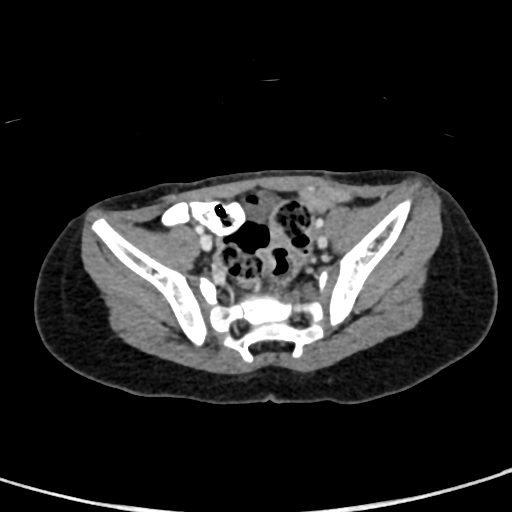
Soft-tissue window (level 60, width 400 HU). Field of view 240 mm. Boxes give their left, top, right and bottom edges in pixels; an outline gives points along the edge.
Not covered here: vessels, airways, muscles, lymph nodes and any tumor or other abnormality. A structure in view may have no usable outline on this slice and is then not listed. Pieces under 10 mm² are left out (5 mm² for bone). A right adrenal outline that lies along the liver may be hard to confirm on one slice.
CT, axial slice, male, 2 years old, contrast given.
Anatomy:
The small intestine is at outline (251, 188) (268, 190) (282, 197) (273, 205) (265, 221) (247, 216) (235, 229) (224, 234) (214, 233) (203, 225) (191, 221) (180, 222) (172, 226) (165, 226) (162, 223) (161, 218) (164, 212) (177, 203) (183, 201) (236, 201); 6.6 cm². The large intestine is at outline (322, 185) (348, 192) (354, 198) (328, 209) (315, 219) (313, 253) (293, 281) (279, 286) (267, 279) (248, 289) (232, 283) (212, 258) (216, 248) (215, 236) (231, 234) (247, 218) (267, 222) (282, 200) (296, 196) (300, 190) (312, 191); 16.0 cm². The bones are at outline (100, 219) (104, 220) (134, 247) (182, 275) (197, 302) (205, 326) (205, 336) (200, 343) (195, 343) (183, 330) (165, 296) (152, 283) (121, 261) (97, 234) (93, 225); outline (202, 279) (208, 280) (213, 285) (215, 304) (221, 308) (230, 308) (253, 298) (272, 298) (288, 305) (291, 309) (284, 323) (296, 330) (308, 329) (316, 322) (309, 313) (298, 310) (298, 307) (316, 302) (321, 308) (321, 317) (317, 324) (322, 334) (306, 343) (298, 356) (294, 355) (295, 344) (292, 341) (260, 339) (249, 345) (251, 359) (248, 361) (225, 341) (227, 338) (238, 341) (250, 333) (255, 326) (245, 318) (239, 317) (231, 321) (226, 330) (216, 330) (210, 320) (213, 306) (206, 300) (200, 289); left=320, top=274, right=326, bottom=285; outline (403, 202) (407, 202) (409, 208) (397, 238) (368, 274) (347, 315) (338, 323) (332, 323) (330, 302) (342, 259) (394, 208). The skin surface is at outline (286, 168) (316, 171) (408, 170) (430, 178) (446, 190) (481, 237) (495, 272) (497, 305) (489, 330) (481, 342) (420, 383) (361, 403) (320, 400) (313, 403) (224, 405) (176, 397) (148, 397) (93, 381) (67, 367) (48, 350) (34, 317) (36, 282) (52, 244) (78, 214) (112, 196) (158, 184).